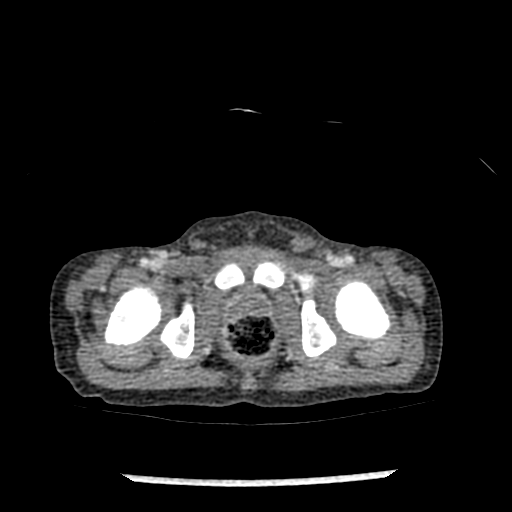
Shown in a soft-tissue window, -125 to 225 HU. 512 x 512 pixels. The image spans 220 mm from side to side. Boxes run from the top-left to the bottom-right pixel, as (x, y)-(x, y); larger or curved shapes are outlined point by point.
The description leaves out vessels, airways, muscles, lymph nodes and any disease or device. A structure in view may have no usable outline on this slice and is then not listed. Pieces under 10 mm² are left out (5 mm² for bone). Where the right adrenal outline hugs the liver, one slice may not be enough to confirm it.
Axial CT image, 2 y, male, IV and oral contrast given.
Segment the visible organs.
Upper right femur: outline (140, 286) (150, 288) (159, 300) (161, 313) (158, 323) (146, 335) (131, 343) (117, 344) (109, 341) (105, 335) (116, 303) (126, 292)
Rectum: outline (251, 311) (266, 312) (273, 316) (278, 324) (280, 334) (279, 344) (275, 354) (269, 359) (258, 361) (239, 359) (222, 342) (221, 330) (224, 323) (232, 316)
Prostate gland: (240, 293)-(265, 307)
Upper left femur: outline (349, 282) (366, 284) (385, 312) (388, 326) (379, 336) (375, 338) (366, 337) (348, 331) (340, 325) (336, 316) (336, 299) (340, 290)
Remaining bones: outline (187, 304) (191, 307) (194, 317) (194, 345) (189, 355) (185, 358) (182, 358) (172, 353) (171, 350) (162, 341) (161, 335) (166, 325) (171, 320) (178, 318); (215, 264)-(243, 289); outline (267, 262) (277, 266) (283, 273) (284, 277) (281, 285) (277, 287) (270, 287) (259, 282) (255, 282) (253, 280) (254, 273) (258, 266) (260, 264); (298, 276)-(311, 289); outline (306, 300) (313, 301) (316, 313) (324, 319) (335, 336) (335, 343) (317, 356) (307, 355) (302, 346) (301, 313) (303, 304)
Body surface (skin): outline (238, 212) (288, 216) (343, 242) (389, 246) (418, 259) (433, 279) (443, 318) (441, 357) (433, 380) (424, 389) (413, 393) (289, 409) (252, 405) (124, 407) (79, 393) (60, 372) (50, 339) (50, 294) (61, 269) (86, 252) (160, 244) (201, 220)